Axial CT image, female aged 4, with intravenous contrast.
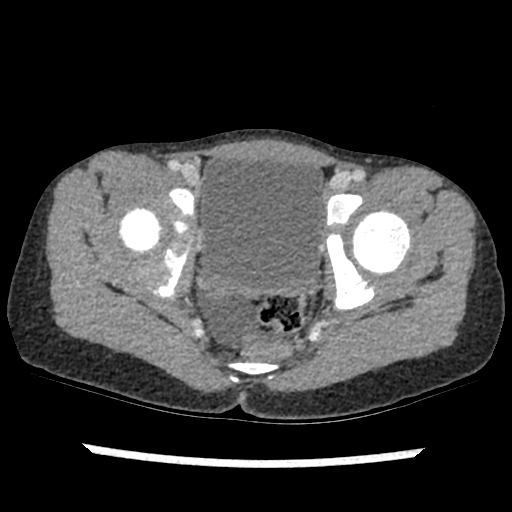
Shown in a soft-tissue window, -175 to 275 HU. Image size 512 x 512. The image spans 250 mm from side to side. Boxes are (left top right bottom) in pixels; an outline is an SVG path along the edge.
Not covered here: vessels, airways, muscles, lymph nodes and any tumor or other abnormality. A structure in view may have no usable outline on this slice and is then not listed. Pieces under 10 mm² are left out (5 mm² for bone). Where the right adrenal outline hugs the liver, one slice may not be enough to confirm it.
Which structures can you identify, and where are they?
Right femoral head: (119 207 160 253). Small intestine at outline M199 274L205 276L213 282L239 293L228 299H209L196 286V277Z. The urinary bladder is at outline M213 157L304 161L319 166L323 194L321 249L315 273L308 281L286 289L251 291L220 283L205 273L201 264L203 176L206 162Z. Rectum: (241 335 294 360). Large intestine at (257 286 310 334). The left femoral head is at outline M378 211L398 216L405 224L409 235V242L403 257L395 268L386 272L372 271L364 267L356 258L353 249L357 227L368 215Z. Other bones: outline M168 249H170L178 257L186 251L187 252L180 275L173 288V293L170 296L163 297L158 293H155L154 291L157 290L160 286L166 285L168 282V278L171 276L170 270L164 260L166 251Z; (169 188 193 214); (174 221 187 233); (229 363 277 373); outline M331 234L339 235L345 256L352 263L361 278L367 283L365 286L367 288L372 287L373 289L374 294L372 298L361 305L341 309L335 304V278L326 243V240Z; (327 194 362 225). Outer skin contour: outline M245 129L285 130L349 150L411 160L439 172L468 195L491 235L505 293V308L497 338L478 370L448 385L377 409L326 419L281 420L237 411L196 413L151 405L48 373L25 359L8 317V293L30 219L49 184L75 163L113 146L175 142Z.